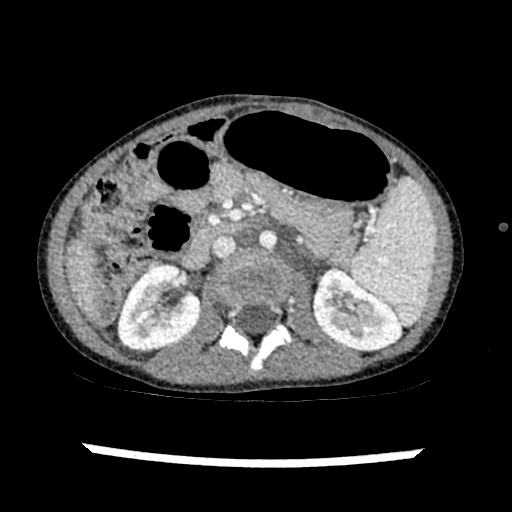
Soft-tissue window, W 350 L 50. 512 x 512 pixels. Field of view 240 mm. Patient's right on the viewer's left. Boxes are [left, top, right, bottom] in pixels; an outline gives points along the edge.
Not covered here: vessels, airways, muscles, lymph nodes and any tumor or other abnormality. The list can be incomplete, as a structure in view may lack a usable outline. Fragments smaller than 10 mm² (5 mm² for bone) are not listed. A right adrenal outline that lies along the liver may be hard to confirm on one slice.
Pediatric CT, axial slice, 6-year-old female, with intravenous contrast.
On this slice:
Liver: [65, 239, 93, 317]. Large bowel: outline 222,114 227,116 227,120 218,132 217,149 178,137 165,141 155,150 150,167 141,175 139,182 139,196 148,205 143,235 155,262 132,282 113,322 105,328 97,327 92,315 94,273 104,257 94,245 75,234 76,213 81,200 92,184 136,142. Right kidney at outline 162,264 176,266 182,277 180,283 163,294 162,302 175,306 181,296 193,292 200,302 199,317 187,334 172,343 147,350 132,349 124,345 118,336 120,312 136,281 150,269. The small bowel is at outline 175,139 188,139 298,194 352,207 354,219 350,231 328,257 318,259 302,236 273,218 265,202 253,191 238,204 228,196 220,203 210,205 177,260 157,256 145,238 145,220 150,204 141,196 141,181 150,170 159,147. Duodenum: outline 236,222 251,222 260,224 262,227 260,229 242,228 230,234 218,235 211,244 210,259 205,266 197,270 191,270 182,265 182,257 194,236 200,229. The stomach is at outline 266,107 288,110 328,124 349,126 374,137 394,167 394,181 389,194 371,205 333,203 291,189 229,159 219,143 224,126 240,112. The left kidney is at outline 331,268 342,271 362,289 393,309 402,329 398,341 378,350 364,351 336,341 320,328 313,312 314,296 321,277. The pancreas is at outline 356,231 360,232 361,236 350,258 349,269 348,271 344,271 336,266 330,260 330,258 339,245 351,233. Spleen at outline 402,176 413,179 425,194 436,231 434,268 426,302 420,316 409,326 403,324 393,306 358,283 351,274 354,256 372,234 384,204. The bone is at [220, 327, 247, 353]; outline 280,326 287,331 289,336 288,339 276,346 264,357 258,368 253,367 252,363 260,351 262,342 270,333. Body surface (skin): outline 230,94 302,98 333,107 398,140 439,179 459,221 462,269 443,324 433,340 413,359 386,373 336,387 289,386 241,394 186,393 151,387 106,369 82,355 60,333 42,298 37,267 42,225 56,196 92,158 149,120 197,100.